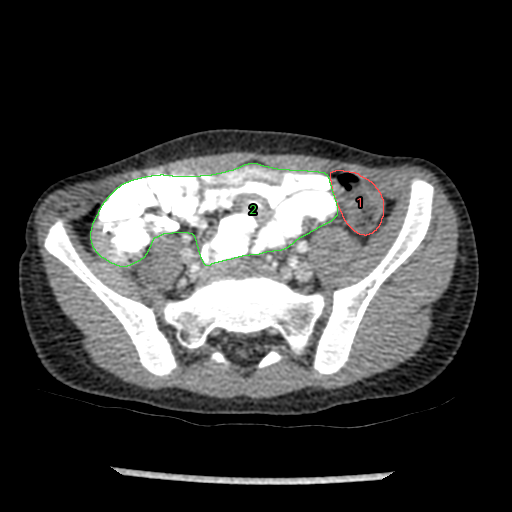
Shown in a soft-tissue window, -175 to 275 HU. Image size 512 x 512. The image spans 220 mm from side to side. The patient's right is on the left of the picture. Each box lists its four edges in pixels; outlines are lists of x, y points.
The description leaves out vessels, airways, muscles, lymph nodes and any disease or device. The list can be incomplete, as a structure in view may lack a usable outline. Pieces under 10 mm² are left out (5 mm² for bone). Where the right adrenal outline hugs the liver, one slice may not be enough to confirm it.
Axial CT image, girl, 4 years old, with intravenous and oral contrast.
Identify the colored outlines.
1: large bowel
2: small bowel
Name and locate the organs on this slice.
Small bowel: outline (248, 163) (324, 172) (336, 201) (337, 215) (284, 249) (243, 255) (210, 265) (203, 263) (194, 236) (187, 232) (164, 233) (155, 237) (145, 256) (127, 266) (109, 262) (93, 248) (90, 239) (92, 223) (103, 202) (121, 184) (160, 174) (210, 175)
Large bowel: outline (335, 170) (358, 173) (371, 181) (380, 192) (383, 199) (383, 216) (379, 226) (372, 233) (366, 235) (359, 234) (344, 220) (331, 186) (330, 172)
Bone: outline (58, 221) (61, 221) (78, 257) (104, 285) (151, 310) (157, 329) (169, 344) (176, 364) (168, 373) (159, 376) (141, 363) (136, 346) (118, 318) (84, 281) (44, 246) (50, 228); outline (254, 277) (266, 277) (296, 293) (305, 296) (318, 294) (323, 298) (321, 313) (301, 349) (293, 348) (271, 325) (246, 332) (228, 331) (217, 326) (208, 332) (201, 345) (193, 348) (179, 341) (177, 327) (164, 317) (164, 309) (170, 302) (186, 300) (198, 288) (214, 280); left=259, top=351, right=280, bottom=367; outline (418, 180) (433, 188) (430, 219) (423, 238) (379, 285) (355, 331) (344, 364) (332, 373) (320, 373) (314, 367) (314, 362) (319, 341) (332, 312) (334, 292) (361, 281) (386, 256) (402, 229) (410, 203) (411, 185)
Body surface (skin): outline (214, 129) (269, 130) (316, 136) (379, 154) (425, 160) (450, 179) (471, 221) (477, 250) (478, 284) (473, 312) (462, 343) (434, 379) (403, 395) (350, 403) (305, 415) (204, 415) (84, 393) (60, 382) (46, 369) (28, 335) (18, 287) (26, 227) (38, 199) (52, 185) (69, 176) (180, 136)